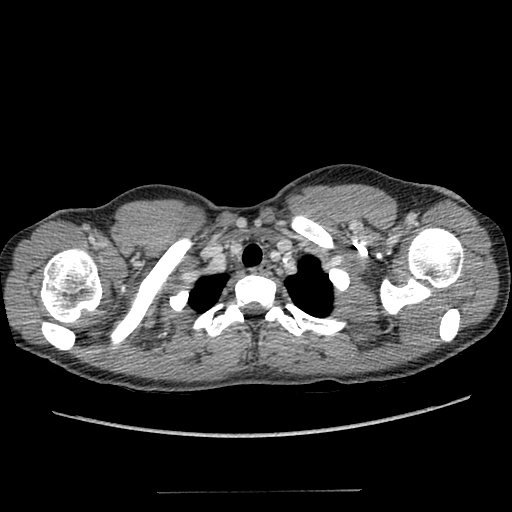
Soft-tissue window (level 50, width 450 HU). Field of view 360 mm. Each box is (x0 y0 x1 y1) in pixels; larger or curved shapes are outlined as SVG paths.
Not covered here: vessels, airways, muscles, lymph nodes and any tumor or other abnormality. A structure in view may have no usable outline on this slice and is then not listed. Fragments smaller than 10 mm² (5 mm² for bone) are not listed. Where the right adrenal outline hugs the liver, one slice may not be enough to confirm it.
Axial CT, girl, 16 years old, with intravenous and oral contrast.
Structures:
[{"structure": "right lung", "location": ["(189 275 225 309)"]},
{"structure": "vertebral canal", "location": ["(244 302 264 320)"]},
{"structure": "esophagus", "location": ["(252 263 271 272)"]},
{"structure": "left lung", "location": ["(286 257 331 315)"]},
{"structure": "left breast", "location": ["outline M339 164L362 166L381 173L395 181L398 184V189L394 192H390L362 183L324 184L305 181L299 178L314 170Z"]},
{"structure": "bone", "location": ["outline M69 249L83 251L92 260L97 269L102 296L92 311L84 308L74 321L63 322L57 320L45 308L40 293L44 268L54 256Z", "(41 322 75 349)", "outline M183 239L189 243L183 255L184 256L173 269L167 264H163L159 267L158 274L164 280L161 283L160 289L155 294L137 326L123 340L116 343L112 334L130 311L139 291L140 284L167 250L174 243Z", "(169 290 188 311)", "outline M251 277H253L254 282L258 286L263 287L269 283L275 286L273 301L269 306H263L258 301H250L241 305L238 309L242 313L243 321L241 322L236 320L232 322L218 335L213 337L208 335L205 328L197 329L194 327L196 320L202 314L218 304H221V307L213 313L211 318L212 320L224 314L230 304H236V286L241 282V280Z", "outline M288 304L295 306L314 318L332 319L341 322L343 326L333 335L318 334L311 329H306L297 336L285 328L276 317L271 321L266 319V314L274 306L279 307L285 315L293 318V314L286 307Z", "outline M298 216H303L320 225L330 235L332 246L323 248L299 234L292 226L294 220Z", "(329 270 349 290)", "outline M410 278H413L427 288L429 290L430 295L419 302L406 304L402 306L394 314L389 313L383 306L380 296V288L382 283L384 280H387L396 287H402L407 283V281Z", "outline M430 228L443 229L452 234L459 241L463 252L460 275L455 281L444 287H436L427 279L416 277L409 268L408 253L411 243L422 231Z", "(439 308 460 341)"]},
{"structure": "body surface (skin)", "location": ["outline M337 164L365 166L408 182L446 188L497 225L510 251V296L501 317L485 336L434 367L398 379L363 384L330 381L305 385L251 383L181 393H148L90 381L33 355L16 341L1 296L0 251L1 246L28 226L59 210L93 208L128 190L151 184L184 188L223 206H250L269 198L308 172Z"]}]